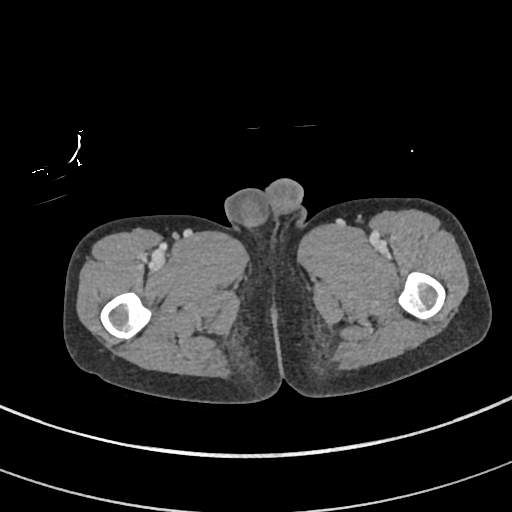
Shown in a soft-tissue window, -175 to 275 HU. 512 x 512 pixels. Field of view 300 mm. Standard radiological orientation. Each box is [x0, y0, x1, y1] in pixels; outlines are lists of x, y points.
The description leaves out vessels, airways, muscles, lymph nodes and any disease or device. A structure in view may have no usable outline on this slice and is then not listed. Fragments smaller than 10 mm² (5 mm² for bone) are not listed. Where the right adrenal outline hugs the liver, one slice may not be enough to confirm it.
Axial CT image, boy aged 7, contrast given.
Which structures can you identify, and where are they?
The gonad (testis) is at [225, 188, 268, 226]. The bones are at [100, 292, 151, 338]; [398, 272, 445, 318]. The skin surface is at outline 277,180 290,180 297,184 306,205 313,211 364,198 418,198 449,211 465,231 487,287 491,317 484,337 472,348 447,361 368,391 312,397 282,388 265,399 243,404 193,403 136,393 107,383 75,363 64,338 64,290 72,254 89,232 113,220 135,216 182,214 217,220 224,213 223,201 228,195.